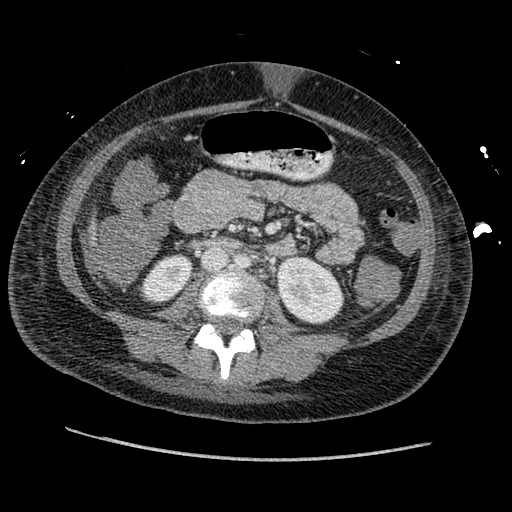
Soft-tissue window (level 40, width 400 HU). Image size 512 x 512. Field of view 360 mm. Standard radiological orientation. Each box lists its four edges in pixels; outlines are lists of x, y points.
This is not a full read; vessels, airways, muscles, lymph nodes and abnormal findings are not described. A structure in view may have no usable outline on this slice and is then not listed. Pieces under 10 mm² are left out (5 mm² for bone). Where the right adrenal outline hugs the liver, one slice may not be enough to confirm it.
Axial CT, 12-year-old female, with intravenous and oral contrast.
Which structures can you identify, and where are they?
| Organ or tissue | Where |
|---|---|
| Stomach | outline (252, 110) (297, 114) (326, 130) (335, 146) (329, 171) (320, 178) (302, 182) (227, 167) (210, 160) (201, 144) (204, 124) (216, 116); area 37.2 cm² |
| Duodenum | outline (213, 237) (231, 238) (241, 242) (243, 244) (243, 247) (241, 249) (237, 249) (223, 245) (204, 245) (195, 249) (191, 249) (189, 246) (189, 244) (193, 240); area 2.4 cm² |
| Small bowel | outline (204, 170) (235, 177) (270, 178) (295, 186) (323, 180) (332, 182) (353, 201) (366, 244) (349, 265) (324, 265) (317, 260) (315, 253) (326, 241) (325, 233) (305, 215) (280, 204) (271, 205) (263, 220) (236, 217) (222, 227) (184, 233) (174, 224) (172, 204) (187, 181); outline (288, 234) (291, 234) (293, 238) (297, 248) (297, 253) (291, 255) (269, 255) (266, 252) (265, 247) (267, 245) (280, 242); area 48.0 cm² |
| Large bowel | outline (141, 152) (151, 155) (158, 175) (167, 183) (169, 223) (157, 253) (143, 265) (137, 277) (128, 284) (107, 286) (95, 281) (85, 269) (80, 258) (80, 237) (87, 224) (104, 218) (111, 211) (114, 180) (128, 159); outline (365, 254) (378, 256) (405, 272) (405, 279) (393, 300) (377, 312) (369, 311) (361, 307) (351, 293) (362, 257); outline (390, 206) (402, 219) (417, 218) (421, 223) (422, 232) (420, 242) (416, 253) (412, 256) (401, 254) (396, 248) (390, 232) (384, 229) (381, 225) (381, 211) (384, 208); area 55.8 cm² |
| Right kidney | outline (178, 253) (185, 254) (192, 262) (192, 269) (186, 282) (180, 291) (171, 299) (162, 302) (148, 301) (141, 293) (141, 287) (144, 280) (150, 271) (161, 260); area 8.6 cm² |
| Left kidney | outline (291, 258) (306, 258) (316, 262) (337, 281) (341, 290) (342, 302) (339, 311) (331, 319) (322, 323) (311, 323) (296, 316) (285, 305) (278, 289) (277, 272) (280, 265); area 16.2 cm² |
| Bone | outline (206, 324) (210, 324) (213, 327) (215, 333) (220, 337) (225, 348) (227, 348) (232, 339) (238, 336) (243, 330) (248, 329) (252, 333) (254, 347) (248, 352) (236, 352) (233, 355) (229, 365) (229, 372) (225, 379) (221, 376) (220, 361) (216, 352) (212, 349) (204, 348) (195, 342) (195, 338) (200, 329); outline (220, 275) (222, 275) (226, 279) (237, 278) (236, 281) (239, 285) (232, 289) (232, 291) (228, 295) (228, 298) (235, 304) (234, 307) (239, 312) (247, 312) (247, 314) (244, 317) (232, 313) (225, 313) (219, 315) (213, 314) (210, 313) (207, 309) (206, 306) (208, 304) (205, 303) (202, 298) (204, 289) (211, 281) (219, 277) |
| Body surface (skin) | outline (225, 62) (273, 62) (299, 66) (360, 90) (409, 129) (453, 193) (471, 233) (469, 301) (463, 321) (444, 358) (430, 377) (404, 400) (365, 415) (319, 423) (230, 423) (186, 417) (130, 403) (66, 375) (36, 356) (20, 337) (8, 299) (10, 255) (22, 216) (47, 172) (77, 138) (131, 96) (177, 74) |